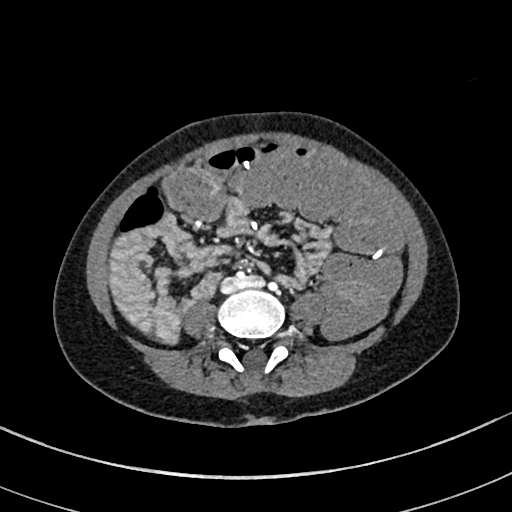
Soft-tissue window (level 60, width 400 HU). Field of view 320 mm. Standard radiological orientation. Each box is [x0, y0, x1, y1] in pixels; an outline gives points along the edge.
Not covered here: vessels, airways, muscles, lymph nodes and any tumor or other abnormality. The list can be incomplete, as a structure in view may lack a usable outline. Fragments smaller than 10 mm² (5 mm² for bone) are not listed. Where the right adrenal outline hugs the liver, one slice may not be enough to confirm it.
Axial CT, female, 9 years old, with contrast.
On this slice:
[{"structure": "small bowel", "location": ["outline 166,213 173,214 174,221 188,233 194,244 227,246 271,268 268,275 251,259 241,257 186,278 173,277 167,294 171,298 185,299 192,295 193,288 205,274 221,272 211,297 185,311 176,345 156,341 130,325 112,301 108,288 108,254 113,241 125,234 157,226 with a hole 159,235 180,270 173,272 167,267 155,270 158,302 154,307 151,304 155,296 151,282 139,269 139,263 142,260 148,265 153,263 147,250", "[182, 215, 195, 224]", "outline 235,196 249,211 249,218 259,224 275,221 283,211 292,213 313,226 332,226 333,233 330,240 333,249 321,261 318,272 309,276 305,287 285,286 273,277 277,273 290,277 295,272 297,258 291,245 280,244 271,247 251,234 219,236 216,223 225,215 230,200 with a hole 280,223 290,223 294,227 288,239 281,238 270,230 273,225"]},
{"structure": "large bowel", "location": ["outline 258,141 292,142 323,152 363,177 392,208 404,236 404,250 399,257 403,277 399,289 389,301 385,316 373,327 335,340 326,339 319,332 327,307 321,288 321,267 335,253 337,223 333,215 322,223 313,223 296,208 282,209 277,204 250,207 238,195 232,194 222,215 211,220 174,211 164,199 159,222 123,233 119,231 128,206 151,184 156,184 161,191 162,178 173,169 220,148"]},
{"structure": "bone", "location": ["outline 222,348 227,348 232,351 243,368 241,371 238,371 229,362 220,359 218,354", "[219, 290, 283, 337]", "outline 279,346 283,346 287,350 287,355 283,359 278,361 268,372 266,372 265,368 268,361 273,351"]},
{"structure": "body surface (skin)", "location": ["outline 280,110 316,114 349,128 383,153 420,192 441,227 457,275 459,314 451,338 423,367 383,393 346,409 280,425 237,428 192,425 147,415 113,401 72,368 62,352 54,328 54,288 76,228 114,178 168,134 186,124 213,116"]}]